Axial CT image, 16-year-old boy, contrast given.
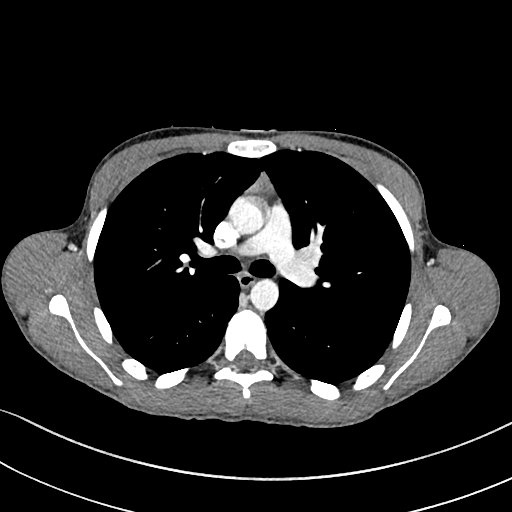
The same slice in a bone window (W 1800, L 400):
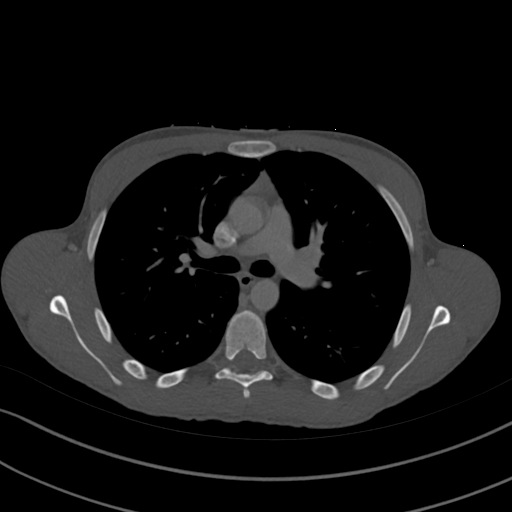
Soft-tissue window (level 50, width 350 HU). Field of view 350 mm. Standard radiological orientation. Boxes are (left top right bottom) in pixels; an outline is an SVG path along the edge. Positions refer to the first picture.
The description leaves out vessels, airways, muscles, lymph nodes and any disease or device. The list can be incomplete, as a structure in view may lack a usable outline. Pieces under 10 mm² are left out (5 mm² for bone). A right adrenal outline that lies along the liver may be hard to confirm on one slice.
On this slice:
[{"structure": "spinal canal", "location": ["(235 351 254 369)"]},
{"structure": "right lung", "location": ["outline M215 152L251 158L256 166L255 180L229 204L213 230L211 241H205L199 235L191 238L194 251L200 258L215 257L221 267L230 272L227 275L237 281V306L210 355L194 365L163 373L133 357L114 334L98 297L94 255L110 207L134 179L163 160L183 154L205 156Z with a hole M204 196V231L200 234L197 219Z with a hole M184 252L190 255V263L196 268L192 276L186 269L178 274L174 271L181 264L177 257Z with a hole M161 257L163 259L156 266L147 269Z"]},
{"structure": "left lung", "location": ["outline M279 150L321 152L352 168L389 207L409 251V285L389 342L374 363L337 383L313 379L293 369L279 356L268 336L266 314L278 301L280 281L288 280L303 289L318 283L320 277L316 269L324 253L321 246L326 227L316 221L309 231V242L295 247L290 214L268 174L258 168L261 158Z with a hole M322 281H329L331 286L324 288Z", "(258 260 275 277)"]},
{"structure": "thymus", "location": ["outline M262 171H264L266 174L277 196H264L254 192L244 193V190L247 189L258 179Z"]},
{"structure": "esophagus", "location": ["(237 273 257 292)"]},
{"structure": "bones", "location": ["outline M58 294L65 298L73 324L83 342L102 361L111 373L121 382V384L118 385L115 383L105 369L82 347L77 340L74 330L69 321L62 315L54 314L49 310L50 300L55 295Z", "outline M104 209L105 216L103 223L95 244L93 255L91 259H89L86 250L88 236L96 218Z", "outline M95 308H98L102 312L109 325L111 331V342H108L103 338L97 326L94 316Z", "(122 359 146 379)", "(155 369 186 388)", "outline M225 367L229 368L231 371L237 374H254L261 370H265L272 375V378L269 380L264 379L255 381L250 384L247 388L250 393L249 396L244 397L242 385L233 380L226 378L218 379L215 377V374Z", "(225 310 265 360)", "(228 140 275 157)", "(311 380 339 400)", "outline M375 365H382L384 367L381 375L368 386L361 389H355L354 386L358 377L363 372Z", "outline M379 185L385 188L401 206L411 228L413 236V248L410 247L395 214L380 192L378 188Z", "outline M438 305H442L448 309L450 313L449 323L437 326L429 332L413 360L385 389L384 386L389 381L390 378L413 355L418 348L431 321L434 309Z", "outline M408 304L411 307L409 324L402 340L398 345L394 347V334L402 312Z"]},
{"structure": "skin surface", "location": ["outline M172 126L337 132L363 138L390 151L417 178L432 232L440 240L476 255L492 271L499 289V305L491 326L467 355L435 383L363 421L339 427L153 415L128 407L64 373L46 360L22 333L1 295V264L24 238L67 226L78 216L92 175L110 151L139 134Z"]}]